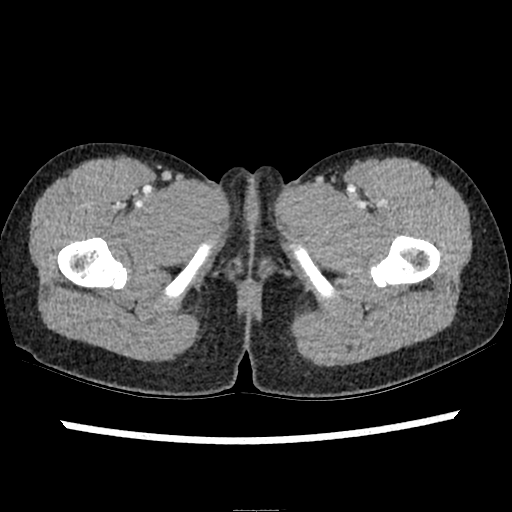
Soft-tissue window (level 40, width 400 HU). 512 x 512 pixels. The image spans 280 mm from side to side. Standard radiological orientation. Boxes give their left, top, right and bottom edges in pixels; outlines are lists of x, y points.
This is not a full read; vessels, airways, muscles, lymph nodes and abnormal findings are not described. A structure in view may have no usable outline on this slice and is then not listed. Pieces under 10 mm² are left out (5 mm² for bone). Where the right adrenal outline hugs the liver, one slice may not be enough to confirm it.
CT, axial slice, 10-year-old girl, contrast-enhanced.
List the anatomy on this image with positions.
Upper right femur at outline (94, 237) (102, 238) (107, 243) (113, 258) (125, 266) (126, 280) (123, 287) (110, 288) (79, 285) (67, 278) (60, 270) (57, 256) (62, 248); area 7.8 cm². Upper left femur: left=371, top=235, right=439, bottom=286; area 7.4 cm². The remaining bones are at outline (203, 244) (209, 246) (207, 254) (203, 261) (183, 290) (176, 296) (169, 296) (166, 293) (166, 288) (187, 266) (198, 249); outline (300, 248) (302, 248) (306, 252) (318, 271) (331, 286) (332, 292) (329, 296) (323, 295) (317, 289) (310, 279) (310, 277) (306, 273) (295, 253). The body surface (skin) is at outline (100, 142) (160, 150) (208, 176) (218, 176) (235, 168) (259, 167) (296, 176) (327, 156) (369, 144) (403, 142) (436, 150) (456, 163) (476, 185) (510, 255) (510, 298) (501, 323) (480, 350) (453, 365) (387, 391) (347, 399) (275, 397) (258, 389) (246, 375) (225, 391) (210, 397) (159, 398) (113, 391) (51, 371) (19, 345) (1, 299) (1, 225) (25, 185) (45, 163) (75, 146).